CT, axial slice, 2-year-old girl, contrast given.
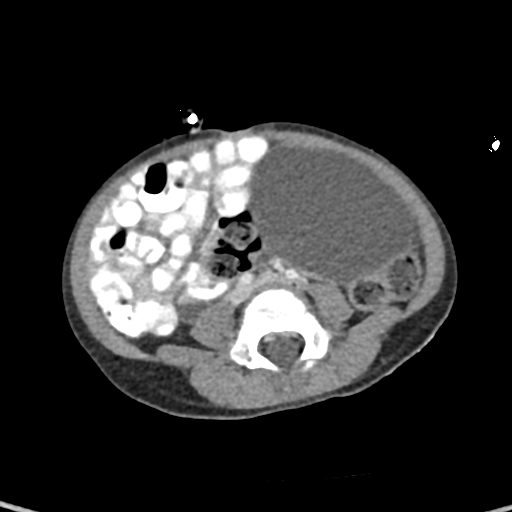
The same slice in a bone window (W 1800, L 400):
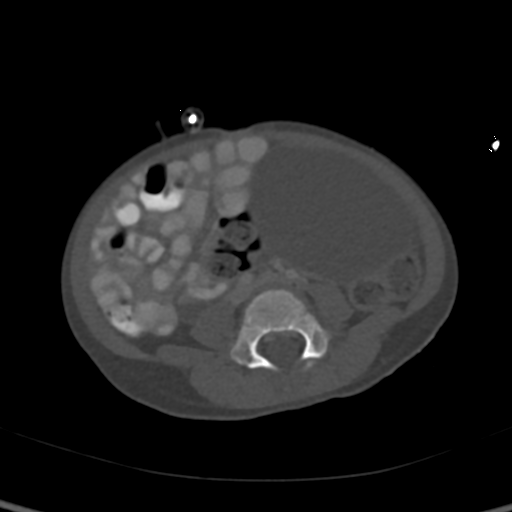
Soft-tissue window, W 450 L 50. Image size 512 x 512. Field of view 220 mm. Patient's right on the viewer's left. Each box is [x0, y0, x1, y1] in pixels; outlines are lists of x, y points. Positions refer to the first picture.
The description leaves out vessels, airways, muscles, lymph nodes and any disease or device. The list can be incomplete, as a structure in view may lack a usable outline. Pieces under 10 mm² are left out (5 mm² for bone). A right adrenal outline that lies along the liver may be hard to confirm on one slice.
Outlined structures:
The small intestine is at outline 249,133 264,136 268,145 249,164 245,205 215,217 213,238 203,258 206,275 212,280 229,283 228,288 212,300 179,293 175,297 179,326 168,336 155,335 137,316 134,308 136,292 129,283 112,283 93,294 86,272 88,242 98,218 117,191 149,161 209,146 219,138. The large intestine is at outline 116,285 129,286 133,292 133,300 131,303 132,311 136,318 146,328 146,330 138,336 133,337 116,329 109,322 104,311 97,302 96,297 100,292; outline 246,207 249,209 253,225 259,232 263,247 262,254 252,271 242,273 232,279 215,279 208,274 205,261 217,232 218,218 222,215 236,214; outline 415,245 419,246 423,270 421,282 415,294 406,301 389,302 373,311 356,308 348,297 347,288 360,278 384,271 407,254. Urinary bladder: outline 278,142 339,149 358,157 382,174 411,208 415,231 408,250 381,270 357,277 346,285 310,275 271,254 254,221 249,185 253,163. Skeleton at outline 280,289 291,292 300,300 305,310 328,334 325,353 320,358 314,359 310,367 305,368 307,360 300,359 305,347 303,336 296,331 270,332 259,339 256,350 271,362 276,370 263,367 249,368 238,363 231,357 230,351 238,338 246,308 256,296. The outer skin contour is at outline 192,119 220,128 241,128 274,121 308,124 359,142 400,168 436,209 455,253 454,298 445,319 430,340 396,369 363,390 256,417 200,419 173,415 148,406 115,386 80,344 69,323 62,294 66,246 78,216 100,185 127,161.